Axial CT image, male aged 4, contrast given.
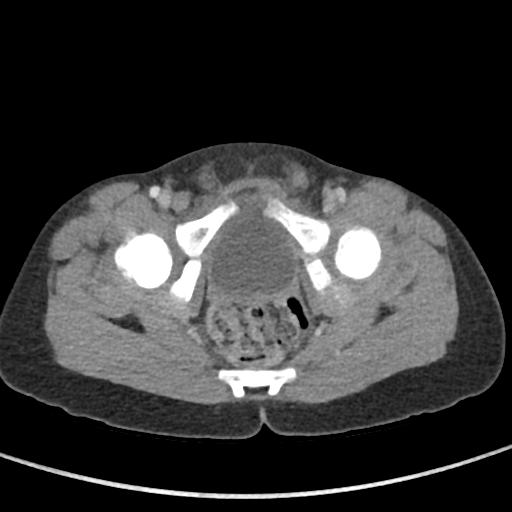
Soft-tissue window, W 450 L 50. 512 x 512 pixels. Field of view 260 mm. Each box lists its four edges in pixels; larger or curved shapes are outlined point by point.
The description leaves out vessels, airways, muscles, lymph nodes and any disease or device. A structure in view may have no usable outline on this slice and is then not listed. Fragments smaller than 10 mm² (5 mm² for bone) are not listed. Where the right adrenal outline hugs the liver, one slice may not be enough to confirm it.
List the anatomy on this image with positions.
Large intestine at outline (296, 288) (307, 306) (312, 326) (304, 340) (286, 357) (277, 344) (268, 343) (258, 337) (242, 303) (272, 300) (284, 296); about 7.4 cm² on this slice. Urinary bladder: outline (243, 213) (268, 217) (288, 231) (298, 251) (297, 284) (270, 299) (243, 301) (224, 297) (210, 300) (207, 296) (208, 250) (220, 228); about 17.5 cm² on this slice. Rectum: outline (229, 299) (235, 300) (239, 304) (253, 333) (261, 342) (275, 345) (281, 350) (283, 357) (278, 364) (241, 368) (230, 364) (218, 353) (208, 335) (204, 316) (211, 304); about 8.3 cm² on this slice. The right femoral head is at outline (139, 231) (150, 232) (161, 237) (171, 250) (172, 266) (169, 275) (163, 283) (154, 288) (143, 288) (134, 284) (125, 278) (115, 265) (114, 257) (118, 246) (125, 239); about 6.7 cm² on this slice. Left femoral head at left=334, top=226, right=381, bottom=278; about 5.0 cm² on this slice. Other bones: outline (190, 260) (198, 260) (200, 263) (200, 269) (191, 296) (187, 301) (185, 301) (183, 299) (179, 299) (176, 297) (171, 293) (170, 290) (172, 285) (182, 275) (185, 265); outline (232, 204) (235, 206) (234, 211) (222, 222) (203, 248) (201, 253) (197, 256) (191, 256) (187, 254) (176, 239) (176, 228) (179, 225) (198, 220) (220, 206) (229, 207); outline (287, 368) (292, 368) (295, 371) (295, 376) (285, 381) (280, 386) (278, 391) (274, 394) (270, 394) (268, 392) (270, 388) (268, 385) (244, 385) (242, 387) (243, 395) (236, 396) (229, 383) (219, 377) (219, 373) (222, 370) (280, 371); outline (272, 200) (278, 200) (288, 210) (296, 214) (325, 223) (329, 228) (326, 243) (314, 253) (304, 251) (301, 244) (288, 229) (278, 219) (268, 213) (268, 203); left=307, top=259, right=330, bottom=290. Outer skin contour at outline (240, 141) (288, 144) (333, 164) (390, 178) (442, 209) (473, 248) (503, 314) (507, 350) (493, 383) (481, 393) (441, 411) (337, 435) (285, 436) (270, 430) (264, 423) (257, 434) (245, 439) (196, 441) (115, 429) (71, 415) (2, 384) (1, 300) (33, 240) (53, 212) (79, 190) (103, 178) (148, 170) (205, 146).